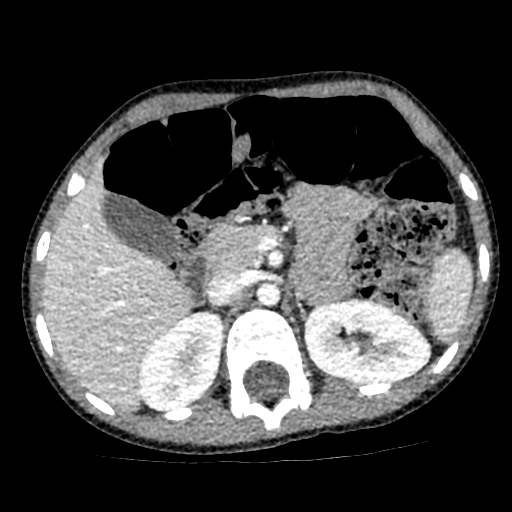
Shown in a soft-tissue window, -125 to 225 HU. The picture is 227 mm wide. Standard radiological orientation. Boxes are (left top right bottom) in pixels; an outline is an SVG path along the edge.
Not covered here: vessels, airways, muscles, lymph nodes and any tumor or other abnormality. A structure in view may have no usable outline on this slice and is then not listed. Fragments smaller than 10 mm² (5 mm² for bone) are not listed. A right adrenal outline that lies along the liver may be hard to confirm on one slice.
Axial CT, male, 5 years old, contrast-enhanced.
Structures:
[{"structure": "liver", "location": ["outline M100 157L99 211L104 231L120 245L169 271L193 298L191 310L164 330L141 355L136 374L139 406L132 414L108 405L70 373L56 352L43 310L44 277L54 233L69 204L85 187Z"]},
{"structure": "gallbladder", "location": ["outline M104 192L131 200L170 222L180 237V247L177 253L167 260L154 259L113 238L105 229L102 220L101 198Z"]},
{"structure": "large bowel", "location": ["outline M256 93L276 97L384 96L445 167L456 195L457 234L440 250L431 270L420 327L385 303L360 297L347 274V261L359 224L387 199L376 180L357 184H322L288 178L279 188L283 200L277 211L267 215L246 213L216 225L184 257L177 273L165 265L180 252L184 243L176 225L154 209L103 185L102 162L106 150L112 140L124 131L148 120L191 109L223 106Z"]},
{"structure": "right kidney", "location": ["outline M200 312L215 314L222 324L221 358L213 382L198 398L184 406L168 410L149 406L138 388L139 368L144 354L173 325Z"]},
{"structure": "duodenum", "location": ["outline M199 246L202 247L203 257L211 269V275L206 289V300L204 305L201 307L195 305L194 294L183 281L180 275L182 266L186 258Z"]},
{"structure": "pancreas", "location": ["outline M225 224L240 227L271 225L279 230L281 238L276 240L265 236L257 247V259L243 269L217 268L212 266L208 261L204 252V246L208 237L216 229Z"]},
{"structure": "vertebral canal", "location": ["outline M259 361L274 362L283 367L287 372L288 381L286 390L284 394L277 399L261 401L253 398L246 389V372L254 363Z"]},
{"structure": "small bowel", "location": ["outline M293 182L312 186L346 185L382 198L358 222L353 233L345 263V273L354 291L348 299L309 305L300 300L290 286L288 267L295 244L296 224L282 208Z"]},
{"structure": "left kidney", "location": ["outline M351 300L377 302L412 324L431 344L426 363L408 377L381 383L350 381L319 368L306 348V320L320 305Z"]},
{"structure": "spleen", "location": ["outline M451 247L461 249L468 256L473 268V283L469 305L458 333L452 340L442 342L430 328L427 304L435 265L442 254Z"]},
{"structure": "bone", "location": ["(36 232 50 260)", "(36 315 52 355)", "(68 173 84 195)", "(86 393 113 414)", "(165 407 191 420)", "outline M255 309L279 315L291 329L311 397L305 409L299 405L291 408L281 417L279 425L270 429L266 428L264 420L259 416L242 414L236 417L231 409V380L226 351L228 335L240 316Z with a hole M258 359L280 363L289 374L290 397L283 399L273 411L258 403H250L242 383L244 370Z", "(360 383 389 396)", "(433 342 457 372)", "(460 174 477 199)", "(479 244 489 280)"]},
{"structure": "body surface (skin)", "location": ["outline M317 71L366 73L401 86L445 127L477 170L495 219L499 273L491 313L471 356L438 394L395 421L369 429L320 435L260 451L225 455L171 454L132 445L91 425L62 399L48 380L30 344L22 311L21 278L26 244L38 211L58 175L114 111L145 90L184 80H256Z"]}]